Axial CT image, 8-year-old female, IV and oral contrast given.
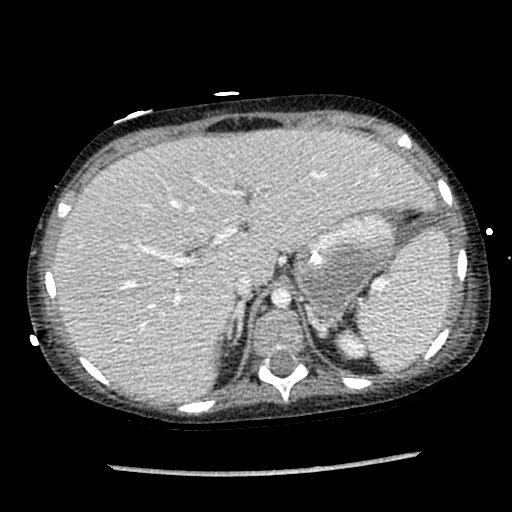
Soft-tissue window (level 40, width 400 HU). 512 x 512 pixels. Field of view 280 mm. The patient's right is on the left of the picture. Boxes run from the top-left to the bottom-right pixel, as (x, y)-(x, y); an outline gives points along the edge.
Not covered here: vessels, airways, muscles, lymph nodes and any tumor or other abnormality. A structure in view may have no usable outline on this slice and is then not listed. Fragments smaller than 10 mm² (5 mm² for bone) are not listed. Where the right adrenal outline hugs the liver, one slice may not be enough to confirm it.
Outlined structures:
[{"structure": "spinal canal", "location": ["(269, 350)-(294, 374)"]},
{"structure": "liver", "location": ["outline (269, 129) (339, 132) (374, 140) (421, 174) (433, 192) (435, 207) (431, 210) (384, 207) (358, 211) (334, 222) (297, 249) (279, 251) (270, 278) (249, 293) (235, 295) (215, 347) (213, 383) (203, 395) (164, 403) (123, 390) (82, 355) (58, 303) (56, 244) (76, 199) (100, 171) (144, 148) (189, 136) (234, 137)"]},
{"structure": "spleen", "location": ["outline (433, 229) (444, 233) (449, 249) (451, 293) (447, 310) (439, 329) (422, 352) (403, 369) (388, 371) (378, 365) (362, 335) (358, 310) (367, 299) (389, 284) (390, 267) (396, 255) (416, 237)"]},
{"structure": "stomach", "location": ["outline (368, 214) (383, 218) (393, 228) (393, 252) (339, 315) (324, 317) (314, 310) (302, 292) (294, 273) (295, 259) (306, 244) (328, 229) (350, 218)"]},
{"structure": "right adrenal gland", "location": ["outline (247, 298) (245, 302) (245, 309) (239, 337) (237, 340) (234, 341) (237, 324) (237, 319) (235, 318) (233, 320) (231, 338) (230, 340) (227, 340) (226, 332) (233, 310) (239, 300)"]},
{"structure": "left adrenal gland", "location": ["outline (306, 305) (308, 305) (319, 318) (334, 321) (337, 324) (335, 328) (329, 328) (327, 330) (327, 335) (325, 337) (319, 337) (311, 325) (306, 312)"]},
{"structure": "left kidney", "location": ["(335, 330)-(367, 359)"]},
{"structure": "bones", "location": ["(45, 272)-(55, 296)", "(58, 203)-(70, 216)", "outline (81, 358) (84, 358) (95, 367) (107, 380) (107, 383) (104, 383) (94, 377) (83, 366) (80, 359)", "(180, 401)-(212, 412)", "outline (300, 364) (305, 368) (307, 373) (304, 377) (295, 382) (291, 386) (286, 400) (282, 396) (281, 392) (273, 384) (262, 380) (259, 375) (260, 367) (267, 366) (271, 374) (283, 379) (289, 376)", "(344, 378)-(369, 388)", "(398, 135)-(410, 147)", "(425, 330)-(447, 358)", "(438, 180)-(451, 203)", "(457, 250)-(466, 278)"]},
{"structure": "skin surface", "location": ["outline (297, 94) (356, 96) (393, 110) (425, 137) (458, 179) (484, 233) (490, 281) (488, 324) (472, 359) (453, 375) (386, 403) (303, 417) (236, 423) (157, 421) (105, 407) (69, 388) (53, 372) (34, 341) (26, 274) (40, 216) (77, 155) (104, 129) (134, 112)"]}]